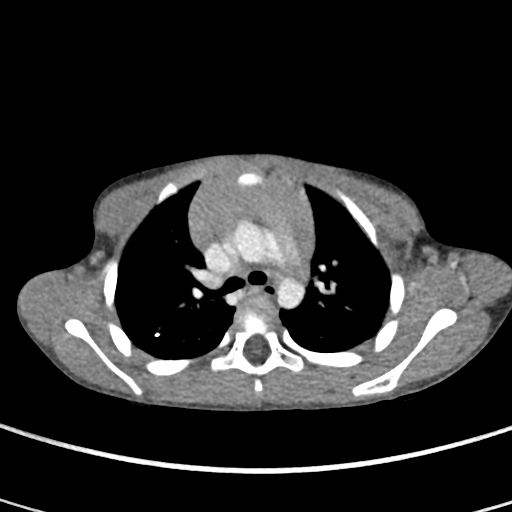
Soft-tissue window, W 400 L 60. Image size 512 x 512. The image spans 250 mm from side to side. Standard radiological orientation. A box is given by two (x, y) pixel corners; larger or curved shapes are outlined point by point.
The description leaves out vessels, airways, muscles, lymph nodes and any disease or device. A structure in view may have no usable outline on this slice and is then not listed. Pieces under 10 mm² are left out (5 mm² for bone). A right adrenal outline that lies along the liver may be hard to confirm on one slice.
Pediatric CT, axial slice, 5-year-old boy, contrast given.
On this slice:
Right lung: outline (191, 186) (194, 189) (185, 209) (183, 232) (187, 247) (199, 257) (199, 265) (181, 259) (172, 264) (191, 276) (189, 294) (194, 302) (190, 310) (194, 307) (199, 310) (203, 298) (208, 296) (209, 302) (222, 300) (233, 312) (231, 322) (214, 347) (191, 357) (159, 357) (139, 347) (124, 330) (116, 306) (118, 269) (128, 243) (153, 210) with a hole (171, 228) (180, 238) (179, 252) (174, 247) with a hole (182, 300) (186, 301) (186, 306) (167, 317) (166, 314); (216, 278)-(242, 293); 26.9 cm². Thymus: outline (223, 170) (233, 172) (237, 176) (236, 183) (242, 187) (257, 184) (275, 171) (289, 174) (300, 183) (309, 203) (313, 226) (307, 272) (300, 262) (296, 240) (289, 230) (283, 224) (262, 221) (252, 215) (242, 216) (221, 241) (213, 241) (204, 249) (198, 249) (190, 235) (190, 207) (203, 181); 16.0 cm². The spinal canal is at (243, 335)-(269, 364). The esophagus is at (260, 283)-(276, 299). The left lung is at outline (310, 190) (325, 195) (351, 218) (379, 257) (389, 280) (387, 305) (375, 332) (337, 351) (316, 351) (301, 345) (280, 317) (282, 311) (297, 310) (304, 303) (310, 286) (322, 296) (337, 293) (337, 282) (329, 276) (326, 280) (321, 277) (328, 273) (325, 263) (318, 263) (317, 270) (313, 271) (317, 234); 22.5 cm². The bones are at outline (70, 319) (77, 319) (83, 324) (89, 336) (103, 354) (119, 370) (132, 379) (141, 391) (139, 394) (137, 394) (121, 377) (114, 372) (85, 340) (71, 334) (66, 329) (65, 323); (104, 263)-(116, 305); (109, 324)-(130, 356); (147, 360)-(188, 375); (159, 183)-(176, 199); outline (249, 313) (261, 318) (266, 327) (265, 331) (267, 333) (273, 332) (276, 335) (278, 343) (285, 350) (301, 359) (303, 365) (301, 369) (294, 371) (285, 366) (276, 366) (265, 373) (258, 374) (248, 373) (233, 367) (215, 370) (212, 368) (211, 364) (214, 359) (225, 357) (230, 352) (236, 340) (236, 334) (245, 331) (244, 319) with a hole (255, 332) (265, 335) (272, 352) (265, 363) (258, 367) (252, 366) (242, 355) (242, 348) (245, 340); (220, 333)-(229, 346); (238, 174)-(260, 184); (255, 380)-(262, 391); outline (284, 331) (287, 332) (290, 338) (298, 346) (310, 352) (351, 352) (359, 356) (361, 360) (356, 364) (350, 366) (332, 366) (310, 361) (304, 355) (292, 348) (284, 341); outline (341, 194) (348, 198) (361, 211) (373, 226) (375, 233) (375, 243) (372, 241) (364, 227) (349, 210) (341, 197); outline (441, 309) (449, 309) (454, 312) (456, 315) (455, 321) (438, 331) (410, 360) (397, 379) (396, 385) (392, 389) (383, 392) (359, 395) (354, 394) (353, 389) (356, 386) (383, 375) (401, 363) (418, 344) (431, 317); (375, 321)-(397, 351); (391, 275)-(404, 313). Skin surface: outline (234, 152) (273, 152) (346, 166) (369, 172) (398, 186) (415, 203) (427, 226) (441, 240) (487, 252) (510, 262) (510, 319) (470, 361) (442, 381) (390, 401) (364, 405) (268, 411) (194, 409) (127, 399) (74, 382) (40, 350) (23, 327) (18, 315) (22, 289) (34, 277) (71, 264) (87, 250) (93, 235) (92, 218) (96, 202) (113, 182) (154, 166).